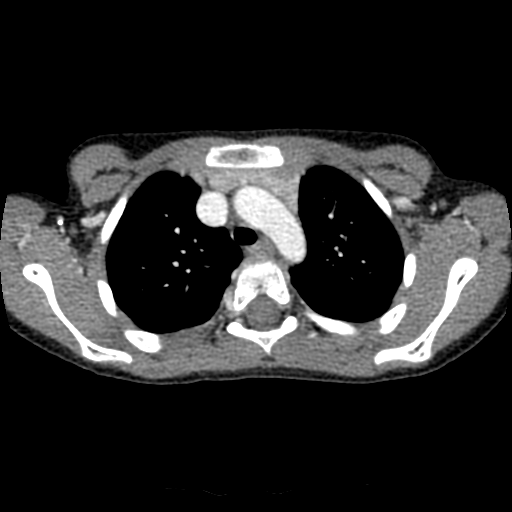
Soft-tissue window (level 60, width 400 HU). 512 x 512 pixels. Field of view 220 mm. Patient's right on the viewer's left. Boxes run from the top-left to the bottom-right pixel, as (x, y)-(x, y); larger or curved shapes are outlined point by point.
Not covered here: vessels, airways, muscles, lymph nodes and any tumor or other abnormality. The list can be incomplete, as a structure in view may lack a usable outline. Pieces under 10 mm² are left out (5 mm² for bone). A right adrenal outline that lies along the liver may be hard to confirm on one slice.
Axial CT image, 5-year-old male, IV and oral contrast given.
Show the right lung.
Outline (161, 173) (174, 174) (196, 187) (196, 218) (208, 228) (224, 229) (239, 249) (240, 259) (230, 271) (217, 305) (206, 319) (177, 329) (153, 331) (139, 325) (117, 302) (110, 283) (107, 255) (131, 199) (147, 180); area 26.7 cm².
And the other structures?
Thymus: outline (285, 167) (293, 167) (299, 171) (297, 214) (293, 213) (279, 196) (254, 183) (239, 185) (226, 193) (212, 189) (208, 185) (208, 178) (212, 174) (225, 170) (270, 170); area 3.9 cm²
Vertebral canal: (246, 297)-(279, 328)
Esophagus: (255, 240)-(272, 251)
Left lung: outline (319, 168) (333, 169) (358, 185) (392, 228) (401, 250) (401, 274) (397, 286) (385, 309) (369, 319) (350, 320) (321, 313) (305, 300) (293, 282) (293, 270) (306, 260) (309, 253) (300, 215) (301, 185) (311, 171); area 22.5 cm²
Bone: outline (33, 263) (40, 264) (47, 270) (52, 281) (57, 304) (68, 321) (92, 343) (103, 348) (125, 352) (131, 357) (130, 362) (117, 359) (93, 360) (83, 355) (79, 342) (53, 311) (48, 303) (45, 292) (23, 274) (24, 267); (97, 280)-(116, 315); (101, 197)-(125, 242); (125, 330)-(160, 352); (207, 144)-(283, 169); outline (289, 316) (292, 316) (296, 319) (295, 328) (278, 338) (271, 345) (268, 352) (258, 343) (250, 339) (234, 335) (227, 330) (227, 327) (232, 322) (236, 321) (248, 330) (268, 332) (271, 330) (278, 329); outline (264, 262) (271, 262) (281, 271) (287, 293) (289, 295) (289, 300) (284, 304) (279, 303) (267, 294) (263, 282) (260, 279) (255, 278) (254, 279) (257, 282) (254, 287) (254, 289) (257, 290) (255, 296) (242, 309) (238, 311) (235, 310) (232, 305) (228, 304) (228, 302) (232, 303) (234, 301) (234, 293) (240, 274) (246, 267); (308, 314)-(354, 334); (364, 180)-(390, 215); outline (464, 257) (470, 258) (476, 263) (477, 271) (464, 285) (452, 310) (437, 329) (431, 342) (430, 355) (421, 361) (391, 359) (376, 363) (374, 358) (380, 351) (409, 344) (425, 331) (439, 314) (444, 304) (448, 276) (453, 264); (380, 303)-(406, 333); (404, 254)-(415, 286)
Body surface (skin): outline (266, 128) (331, 128) (398, 134) (422, 146) (449, 173) (495, 189) (510, 207) (511, 272) (510, 303) (492, 330) (446, 365) (403, 379) (361, 384) (239, 379) (171, 385) (137, 383) (93, 373) (37, 347) (16, 331) (1, 304) (4, 300) (0, 282) (1, 208) (11, 197) (23, 192) (57, 194) (64, 186) (68, 161) (74, 150) (99, 135)